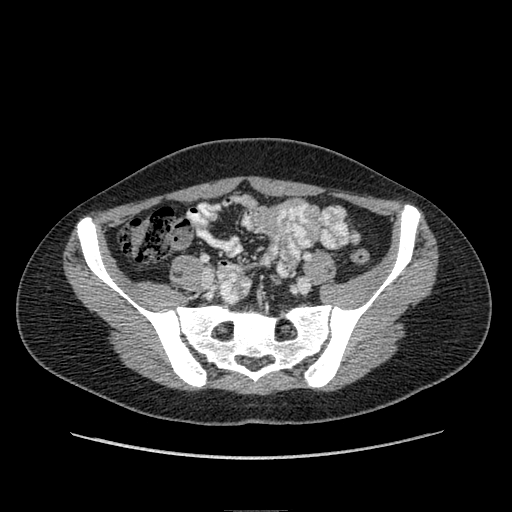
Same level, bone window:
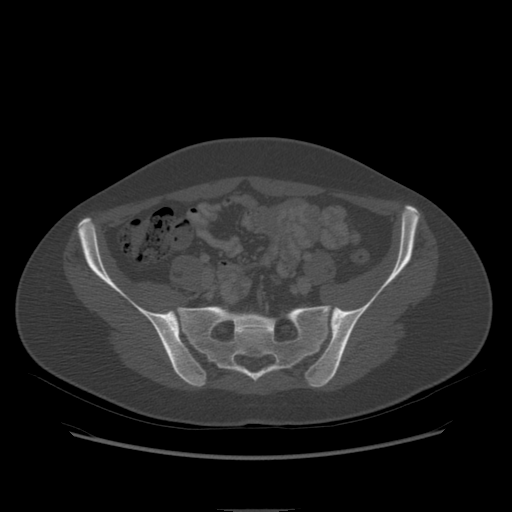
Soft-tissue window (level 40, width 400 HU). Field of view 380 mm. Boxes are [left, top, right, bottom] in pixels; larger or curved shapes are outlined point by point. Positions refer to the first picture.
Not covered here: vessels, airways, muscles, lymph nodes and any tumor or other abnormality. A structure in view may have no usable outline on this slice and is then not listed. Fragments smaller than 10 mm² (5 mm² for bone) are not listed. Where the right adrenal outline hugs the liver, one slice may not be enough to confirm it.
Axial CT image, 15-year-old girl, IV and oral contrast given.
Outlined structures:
Large bowel: outline 164,203 173,205 180,215 186,216 191,221 194,228 191,243 184,249 149,263 135,263 129,260 123,254 117,241 117,232 121,224 134,216 145,215 155,206; [351, 248, 369, 264]; area 19.6 cm²
Small bowel: outline 236,192 251,194 262,206 277,204 288,197 303,198 321,209 328,204 339,204 344,207 347,223 358,233 359,242 330,249 318,241 303,253 295,275 286,278 278,274 274,264 268,268 260,262 269,239 244,228 240,220 245,208 239,204 230,205 213,220 210,229 217,238 224,240 233,233 239,236 244,266 252,284 241,301 228,305 219,296 215,280 215,265 220,252 196,234 194,221 187,210 200,200 215,204; area 48.2 cm²
Bone: outline 407,205 419,213 410,260 359,317 335,374 319,387 309,385 305,373 330,342 331,310 327,316 327,335 316,352 290,367 269,371 256,380 239,371 219,367 189,343 181,330 181,341 205,372 203,385 191,385 174,371 151,322 89,267 77,232 79,222 90,218 105,270 140,307 160,313 172,310 178,319 178,307 218,306 234,314 254,313 273,318 273,338 283,342 298,337 298,330 287,316 293,309 329,305 332,309 336,306 349,310 361,307 371,298 396,262 401,215 with a hole 225,320 234,323 234,338 230,341 212,338 209,334 211,329 with a hole 237,353 255,357 270,353 276,360 274,364 251,372 234,361
Body surface (skin): outline 232,138 283,138 322,146 408,188 442,211 471,244 489,285 489,328 475,356 447,379 394,405 346,419 287,425 197,425 148,417 80,389 42,367 20,337 16,298 24,269 47,233 78,205 144,166 188,146